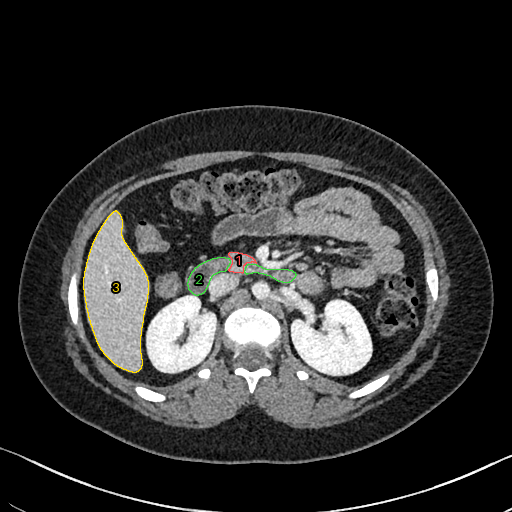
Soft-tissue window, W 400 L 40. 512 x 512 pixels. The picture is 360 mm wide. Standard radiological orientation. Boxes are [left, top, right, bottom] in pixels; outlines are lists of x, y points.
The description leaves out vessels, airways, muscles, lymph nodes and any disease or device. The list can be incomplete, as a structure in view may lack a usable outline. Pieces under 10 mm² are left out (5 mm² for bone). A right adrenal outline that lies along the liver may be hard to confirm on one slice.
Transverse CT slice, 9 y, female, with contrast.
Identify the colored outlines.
1: pancreas
2: duodenum
3: liver
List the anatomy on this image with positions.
[{"structure": "spinal canal", "location": ["[238, 347, 265, 370]"]},
{"structure": "liver", "location": ["outline 115,210 122,219 122,237 148,280 140,336 142,365 136,372 117,366 100,349 88,317 83,289 92,243 107,217"]},
{"structure": "spleen", "location": ["[399, 334, 404, 343]"]},
{"structure": "pancreas", "location": ["outline 229,252 238,252 246,254 252,257 256,263 252,261 247,262 243,266 242,273 229,271 228,269 232,263 232,260 228,255"]},
{"structure": "duodenum", "location": ["outline 217,257 229,258 230,263 226,270 214,274 211,277 203,293 198,295 193,294 188,289 187,285 188,278 191,272 199,264", "outline 247,264 256,264 266,269 288,269 295,272 296,275 291,281 282,282 276,280 269,275 262,273 253,272 246,274 244,270"]},
{"structure": "small intestine", "location": ["outline 331,186 354,188 370,198 381,223 399,234 400,239 394,247 402,253 402,268 382,272 370,286 336,288 330,274 336,269 364,264 371,255 367,243 305,234 241,234 220,244 211,238 215,226 228,217 239,213 254,216 274,207 293,212 299,199 319,196 with a hole 337,211 350,216 342,217 336,213", "[294, 271, 324, 296]"]},
{"structure": "large intestine", "location": ["[134, 222, 170, 253]", "[154, 271, 182, 298]", "outline 269,168 294,170 305,187 288,203 265,206 253,213 236,210 194,215 191,211 178,209 171,201 170,191 176,183 187,179 196,181 203,172 240,173", "[375, 273, 419, 337]"]},
{"structure": "right kidney", "location": ["outline 184,296 197,297 201,311 210,311 215,315 214,338 208,353 197,365 184,371 167,373 156,368 151,362 146,347 146,334 155,315"]},
{"structure": "left kidney", "location": ["outline 332,299 342,299 353,305 361,316 372,343 372,352 367,363 360,370 347,375 328,375 311,367 297,352 291,336 291,323 296,319 327,335 328,325 324,309"]},
{"structure": "skeleton", "location": ["[68, 275, 77, 323]", "[136, 387, 164, 401]", "[198, 369, 210, 378]", "[225, 308, 279, 346]", "outline 239,367 249,372 253,372 261,368 267,368 270,371 270,374 268,376 262,375 259,377 253,391 251,392 249,390 247,380 242,375 238,375 235,373 235,370", "[297, 371, 308, 380]", "outline 383,376 388,377 377,389 358,397 350,396 353,392 359,390 369,383", "[426, 269, 437, 299]"]},
{"structure": "outer skin contour", "location": ["outline 250,105 332,114 392,139 417,157 455,196 473,223 489,262 493,286 491,325 485,346 469,375 446,399 405,429 345,455 304,463 206,463 144,451 65,410 37,377 22,341 18,290 24,259 40,218 64,186 109,146 147,124 194,110"]}]